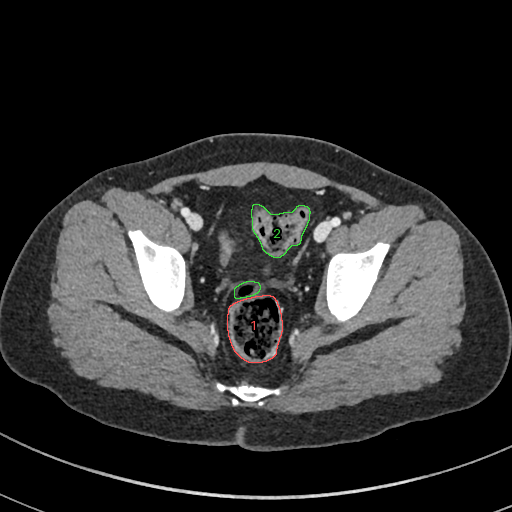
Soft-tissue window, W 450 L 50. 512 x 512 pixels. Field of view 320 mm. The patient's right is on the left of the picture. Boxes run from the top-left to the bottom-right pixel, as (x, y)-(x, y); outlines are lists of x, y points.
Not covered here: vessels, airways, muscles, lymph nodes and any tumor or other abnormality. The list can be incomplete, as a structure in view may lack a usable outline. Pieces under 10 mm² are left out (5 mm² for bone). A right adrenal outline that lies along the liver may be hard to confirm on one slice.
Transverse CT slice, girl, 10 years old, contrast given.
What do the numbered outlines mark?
1: rectum
2: large intestine
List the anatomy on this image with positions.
- Rectum: outline (262, 295) (273, 296) (277, 301) (281, 313) (282, 331) (276, 354) (272, 358) (262, 362) (248, 362) (241, 358) (231, 345) (227, 330) (228, 308) (237, 301)
- Large intestine: outline (246, 281) (258, 282) (260, 285) (259, 291) (250, 296) (235, 298) (234, 288); outline (253, 204) (263, 206) (271, 214) (291, 212) (298, 205) (307, 206) (310, 211) (309, 220) (301, 236) (300, 243) (292, 245) (280, 257) (273, 257) (266, 253) (262, 249) (252, 229) (251, 209)
- Bones: outline (136, 230) (140, 230) (150, 241) (158, 245) (175, 249) (184, 261) (183, 297) (179, 305) (171, 311) (163, 310) (155, 305) (144, 287) (133, 243) (128, 234) (128, 232); outline (243, 385) (248, 387) (252, 386) (254, 388) (263, 388) (272, 391) (278, 390) (279, 392) (277, 394) (272, 392) (253, 401) (247, 401) (236, 395) (229, 389) (233, 387) (238, 388); outline (379, 242) (386, 243) (389, 247) (369, 295) (354, 315) (346, 320) (339, 320) (330, 311) (327, 304) (327, 271) (330, 261) (339, 253) (360, 253) (369, 250)
- Skin surface: outline (238, 132) (288, 134) (335, 144) (425, 188) (457, 217) (486, 252) (510, 303) (510, 366) (484, 399) (461, 411) (404, 425) (356, 443) (287, 451) (252, 451) (234, 446) (174, 443) (104, 425) (74, 410) (50, 391) (24, 379) (1, 359) (1, 287) (34, 229) (56, 205) (104, 170) (150, 158) (209, 136)